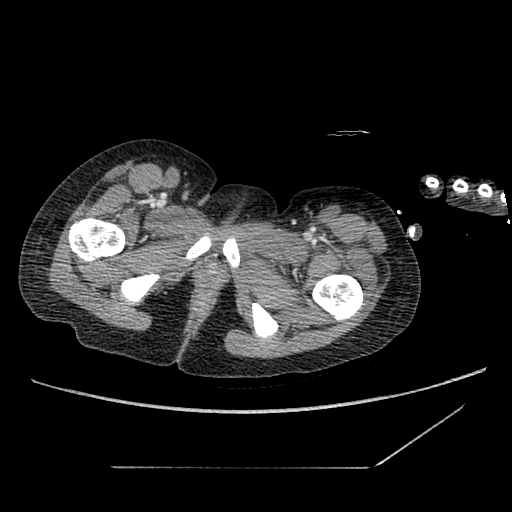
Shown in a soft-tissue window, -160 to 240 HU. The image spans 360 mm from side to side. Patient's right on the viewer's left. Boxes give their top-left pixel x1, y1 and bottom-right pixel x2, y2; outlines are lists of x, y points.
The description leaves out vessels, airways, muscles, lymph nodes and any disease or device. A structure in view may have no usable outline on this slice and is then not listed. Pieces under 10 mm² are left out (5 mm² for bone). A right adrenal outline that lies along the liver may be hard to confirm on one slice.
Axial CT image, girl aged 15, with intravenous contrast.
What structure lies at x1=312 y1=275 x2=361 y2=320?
Left proximal femur.
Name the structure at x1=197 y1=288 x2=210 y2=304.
Rectum.
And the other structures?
- Right proximal femur: x1=69 y1=218 x2=124 y2=261; about 9.0 cm² on this slice
- Other bones: outline [150, 273, 156, 274, 158, 278, 137, 301, 129, 300, 122, 293, 121, 286, 125, 280, 136, 278]; outline [204, 236, 209, 238, 210, 241, 208, 249, 196, 257, 189, 259, 187, 257, 188, 250]; x1=223 y1=238 x2=239 y2=266; x1=252 y1=303 x2=277 y2=337; x1=409 y1=227 x2=414 y2=236; x1=426 y1=178 x2=438 y2=187; x1=453 y1=179 x2=467 y2=192; x1=478 y1=184 x2=491 y2=196; x1=501 y1=195 x2=504 y2=200
- Outer skin contour: outline [142, 139, 169, 142, 191, 152, 203, 160, 223, 184, 241, 184, 265, 191, 280, 204, 277, 206, 279, 212, 287, 206, 283, 204, 304, 190, 345, 186, 365, 190, 380, 198, 397, 214, 404, 230, 409, 224, 418, 222, 423, 234, 418, 241, 410, 240, 409, 243, 419, 269, 419, 298, 407, 326, 374, 353, 321, 371, 276, 377, 208, 378, 188, 375, 174, 367, 150, 365, 90, 349, 68, 326, 37, 316, 26, 304, 18, 281, 22, 246, 36, 214, 58, 185, 84, 162, 118, 144]; x1=421 y1=176 x2=505 y2=214